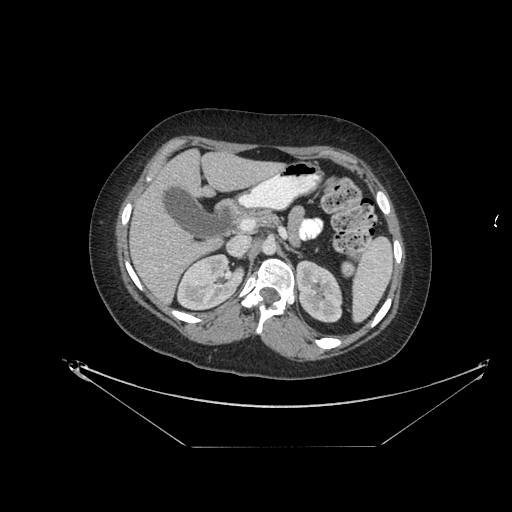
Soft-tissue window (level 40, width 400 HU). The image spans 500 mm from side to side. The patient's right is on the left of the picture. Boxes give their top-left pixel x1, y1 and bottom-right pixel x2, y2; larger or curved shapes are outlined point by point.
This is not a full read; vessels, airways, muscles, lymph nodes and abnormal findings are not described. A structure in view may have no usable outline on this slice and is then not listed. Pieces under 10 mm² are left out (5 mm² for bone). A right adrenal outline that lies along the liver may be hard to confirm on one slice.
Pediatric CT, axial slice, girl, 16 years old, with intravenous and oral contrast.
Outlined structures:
| Organ or tissue | Where |
|---|---|
| Spinal canal | outline [265, 287, 273, 288, 279, 295, 278, 299, 275, 301, 267, 301, 263, 298, 260, 294, 260, 291, 262, 288] |
| Liver | outline [193, 148, 201, 156, 219, 151, 249, 160, 282, 162, 285, 165, 251, 185, 229, 191, 216, 190, 213, 196, 194, 197, 179, 186, 171, 186, 163, 193, 165, 212, 177, 225, 198, 242, 215, 240, 218, 244, 183, 270, 171, 302, 166, 305, 150, 291, 136, 271, 129, 249, 130, 224, 138, 198, 164, 166, 178, 154] |
| Gallbladder | outline [171, 188, 180, 188, 184, 190, 209, 214, 215, 214, 222, 209, 227, 209, 229, 212, 229, 222, 226, 227, 207, 238, 199, 238, 192, 235, 173, 219, 166, 210, 164, 194] |
| Spleen | outline [379, 236, 386, 238, 391, 246, 391, 275, 371, 312, 362, 320, 354, 321, 352, 314, 353, 279, 363, 253] |
| Stomach | outline [297, 161, 313, 163, 320, 168, 323, 174, 320, 183, 310, 194, 297, 197, 282, 210, 263, 207, 246, 208, 238, 203, 238, 195, 275, 176, 285, 167] |
| Pancreas | outline [263, 209, 268, 209, 272, 211, 279, 218, 280, 224, 275, 227, 257, 225, 256, 221, 252, 216, 252, 213] |
| Duodenum | outline [234, 221, 237, 222, 240, 227, 241, 232, 238, 234, 231, 232, 228, 228, 229, 224] |
| Small intestine | outline [224, 198, 233, 199, 241, 208, 240, 213, 233, 219, 231, 218, 230, 210, 227, 207, 223, 207, 217, 211, 214, 209, 214, 205]; outline [298, 205, 303, 207, 303, 216, 305, 218, 320, 218, 322, 220, 322, 228, 316, 237, 311, 239, 303, 239, 298, 247, 293, 247, 288, 240, 288, 216, 292, 208] |
| Large intestine | outline [332, 176, 350, 178, 361, 190, 363, 197, 372, 199, 378, 220, 371, 240, 361, 253, 353, 274, 349, 277, 344, 277, 341, 272, 346, 255, 337, 252, 332, 244, 335, 233, 331, 225, 332, 215, 325, 212, 320, 205, 324, 183] |
| Left adrenal gland | outline [283, 242, 285, 242, 290, 248, 299, 252, 300, 254, 288, 250, 284, 246] |
| Right kidney | outline [217, 254, 225, 255, 230, 271, 232, 272, 239, 267, 243, 269, 243, 277, 240, 283, 228, 298, 213, 307, 197, 310, 184, 307, 177, 299, 177, 291, 185, 272, 197, 261] |
| Left kidney | outline [302, 260, 313, 262, 326, 269, 337, 282, 342, 301, 340, 306, 341, 315, 336, 321, 324, 322, 315, 319, 302, 306, 299, 300, 300, 292, 296, 275, 297, 265] |
| Skeleton | outline [128, 204, 131, 206, 131, 210, 127, 221, 123, 223, 122, 213, 124, 208]; outline [126, 262, 130, 265, 137, 276, 141, 288, 139, 288, 136, 285, 130, 276, 126, 268]; outline [174, 310, 192, 315, 198, 318, 199, 321, 190, 323, 181, 320, 172, 313]; outline [270, 259, 276, 259, 283, 262, 291, 270, 293, 275, 293, 300, 290, 303, 287, 301, 285, 302, 285, 308, 281, 313, 274, 314, 267, 318, 262, 324, 261, 331, 258, 332, 256, 330, 261, 317, 260, 306, 262, 305, 266, 310, 276, 309, 274, 303, 277, 302, 281, 296, 274, 287, 265, 286, 259, 290, 262, 299, 257, 303, 252, 304, 250, 307, 247, 307, 242, 304, 247, 294, 240, 294, 248, 279, 253, 278, 256, 280, 258, 278, 257, 273, 260, 267, 266, 260]; outline [325, 337, 335, 338, 339, 340, 340, 343, 335, 347, 322, 348, 316, 343, 316, 340, 320, 340]; outline [388, 299, 391, 302, 387, 311, 376, 324, 372, 325, 371, 324, 376, 314]; outline [379, 192, 382, 193, 387, 199, 389, 205, 389, 211, 387, 213, 385, 213, 378, 204, 377, 197]; outline [395, 241, 399, 243, 401, 248, 401, 258, 398, 262, 394, 256, 393, 251] |
| Outer skin contour | outline [197, 108, 334, 116, 361, 126, 383, 143, 421, 205, 431, 240, 431, 277, 425, 306, 411, 336, 397, 354, 364, 369, 315, 379, 281, 381, 201, 369, 150, 349, 130, 337, 117, 324, 96, 288, 90, 267, 88, 235, 94, 204, 111, 172, 149, 130, 174, 114] |